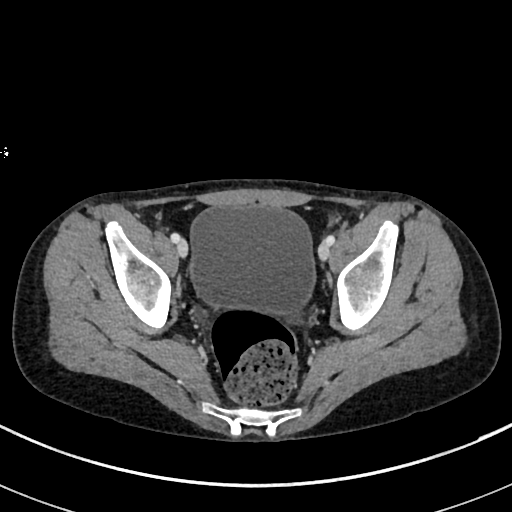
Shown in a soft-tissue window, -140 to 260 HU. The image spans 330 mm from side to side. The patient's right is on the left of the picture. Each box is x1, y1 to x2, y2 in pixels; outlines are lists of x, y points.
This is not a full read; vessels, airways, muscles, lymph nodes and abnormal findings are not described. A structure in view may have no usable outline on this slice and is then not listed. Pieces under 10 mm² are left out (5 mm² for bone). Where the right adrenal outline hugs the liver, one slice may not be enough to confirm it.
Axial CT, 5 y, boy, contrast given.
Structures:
[{"structure": "urinary bladder", "location": ["outline [244, 205, 284, 208, 306, 223, 311, 235, 315, 278, 308, 300, 297, 311, 275, 314, 251, 307, 222, 307, 204, 301, 196, 292, 190, 277, 190, 229, 194, 219, 211, 207]"]},
{"structure": "rectum", "location": ["outline [228, 309, 264, 312, 280, 320, 295, 335, 296, 377, 290, 393, 282, 402, 245, 406, 233, 401, 224, 391, 210, 345, 209, 329, 214, 317]"]},
{"structure": "bones", "location": ["outline [111, 221, 117, 222, 129, 241, 168, 277, 169, 307, 166, 320, 159, 328, 142, 321, 127, 304, 120, 291, 105, 230]", "outline [208, 400, 216, 400, 221, 408, 225, 410, 236, 410, 240, 408, 273, 413, 283, 410, 291, 411, 299, 409, 301, 412, 299, 415, 290, 417, 280, 422, 276, 426, 273, 435, 267, 433, 267, 424, 255, 425, 253, 423, 248, 424, 243, 422, 239, 423, 241, 428, 240, 432, 238, 434, 233, 434, 231, 432, 230, 425, 226, 420, 222, 418, 221, 419, 217, 415, 204, 412, 203, 404]", "outline [386, 220, 397, 226, 390, 284, 379, 309, 361, 327, 352, 330, 341, 320, 337, 280, 341, 271, 370, 246]"]},
{"structure": "skin surface", "location": ["outline [230, 178, 300, 180, 357, 190, 399, 192, 418, 198, 447, 217, 476, 249, 495, 293, 501, 344, 489, 375, 477, 387, 451, 401, 392, 423, 325, 439, 251, 445, 196, 441, 130, 427, 65, 405, 35, 388, 16, 360, 12, 316, 22, 264, 37, 236, 67, 209, 97, 194]"]}]